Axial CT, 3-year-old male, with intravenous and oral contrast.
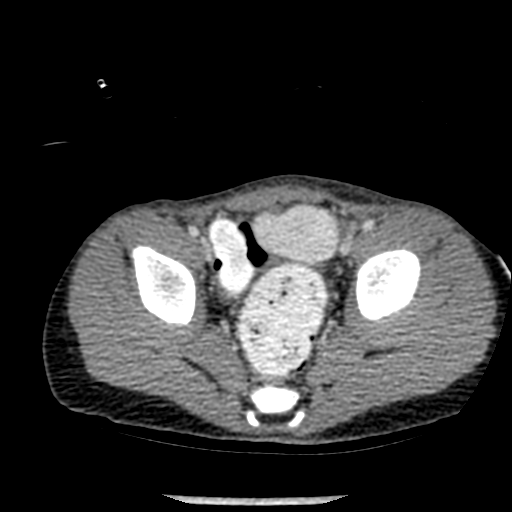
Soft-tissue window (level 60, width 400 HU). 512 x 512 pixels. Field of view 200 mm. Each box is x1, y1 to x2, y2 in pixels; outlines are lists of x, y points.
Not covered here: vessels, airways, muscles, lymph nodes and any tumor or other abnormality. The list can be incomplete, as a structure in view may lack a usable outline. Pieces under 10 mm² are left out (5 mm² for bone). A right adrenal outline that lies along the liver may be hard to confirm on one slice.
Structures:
The large intestine is at outline [293, 203, 313, 203, 332, 210, 339, 219, 341, 236, 334, 255, 323, 268, 330, 299, 311, 357, 292, 378, 271, 382, 260, 379, 251, 371, 238, 342, 235, 326, 240, 301, 225, 304, 217, 296, 207, 228, 217, 217, 249, 216]. Bones at outline [138, 246, 149, 247, 179, 262, 191, 274, 195, 287, 195, 300, 193, 313, 186, 324, 168, 323, 145, 307, 139, 293, 132, 254]; x1=248 y1=412 x2=257 y2=426; x1=251 y1=386 x2=298 y2=412; x1=290 y1=412 x2=302 y2=425; outline [402, 249, 414, 254, 419, 263, 419, 275, 412, 299, 396, 312, 376, 320, 365, 317, 358, 307, 356, 296, 358, 271, 368, 259, 387, 251]. Skin surface: outline [286, 174, 340, 180, 433, 206, 510, 262, 507, 299, 510, 307, 489, 359, 461, 406, 447, 417, 422, 427, 353, 442, 302, 447, 221, 442, 139, 429, 84, 415, 62, 404, 53, 393, 44, 368, 44, 321, 56, 284, 86, 237, 109, 216, 134, 204, 193, 197].